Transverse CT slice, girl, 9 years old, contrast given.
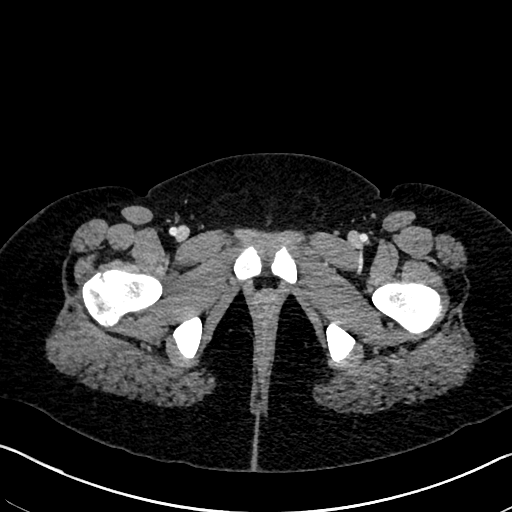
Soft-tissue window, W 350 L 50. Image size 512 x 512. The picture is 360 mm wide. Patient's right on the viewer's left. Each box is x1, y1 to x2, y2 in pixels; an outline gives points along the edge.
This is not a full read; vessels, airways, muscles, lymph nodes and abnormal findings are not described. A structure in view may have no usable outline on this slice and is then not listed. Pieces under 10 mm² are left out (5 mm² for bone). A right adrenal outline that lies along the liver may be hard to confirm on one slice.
Structures:
The rectum is at outline [264, 290, 270, 291, 274, 295, 275, 299, 275, 308, 273, 315, 267, 319, 260, 318, 257, 315, 254, 305, 255, 295, 258, 292]; 2.6 cm². Right proximal femur: outline [110, 269, 151, 276, 160, 283, 162, 292, 159, 299, 152, 305, 127, 312, 114, 324, 106, 327, 98, 323, 89, 313, 84, 302, 82, 286, 96, 273]; 15.8 cm². Left proximal femur at outline [388, 283, 421, 284, 436, 291, 441, 299, 441, 310, 436, 321, 426, 330, 414, 333, 380, 311, 375, 306, 372, 295, 377, 288]; 12.7 cm². The other bones are at outline [193, 317, 197, 317, 201, 322, 201, 336, 194, 355, 190, 358, 187, 358, 181, 353, 178, 348, 173, 333, 181, 324]; outline [249, 247, 252, 247, 259, 257, 261, 264, 260, 271, 255, 275, 252, 275, 244, 279, 240, 279, 235, 274, 234, 265, 236, 260]; outline [283, 247, 285, 248, 295, 264, 296, 279, 292, 283, 275, 274, 272, 271, 271, 266, 274, 261, 275, 255]; outline [332, 323, 341, 328, 354, 340, 354, 344, 348, 354, 339, 361, 335, 361, 330, 355, 326, 337, 326, 330, 328, 326]. Skin surface: outline [262, 152, 324, 158, 353, 170, 384, 192, 405, 183, 437, 186, 471, 200, 510, 227, 510, 411, 461, 429, 434, 445, 383, 461, 331, 471, 257, 475, 205, 471, 179, 463, 158, 463, 137, 457, 73, 433, 29, 405, 1, 399, 2, 243, 44, 207, 74, 192, 103, 186, 145, 192, 202, 164, 228, 156].